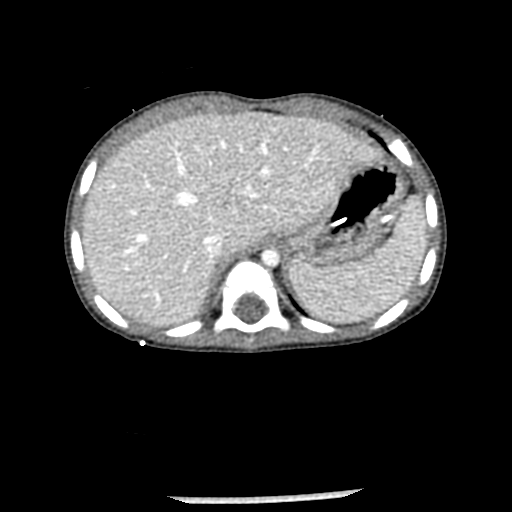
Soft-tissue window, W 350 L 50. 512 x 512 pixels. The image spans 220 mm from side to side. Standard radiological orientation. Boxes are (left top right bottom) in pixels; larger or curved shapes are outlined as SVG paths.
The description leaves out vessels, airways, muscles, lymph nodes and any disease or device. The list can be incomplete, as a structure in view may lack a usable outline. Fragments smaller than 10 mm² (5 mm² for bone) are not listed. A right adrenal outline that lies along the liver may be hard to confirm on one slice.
Pediatric CT, axial slice, boy, younger than 2 years, IV contrast given.
Anatomy:
- Liver: outline M230 112H269L334 122L383 155L354 164L324 207L299 229L282 236L269 232L248 247L219 258L213 267L204 301L192 318L165 328L144 324L117 309L94 285L81 231L82 213L90 188L107 158L150 128L177 118Z; about 71.5 cm² on this slice
- Spinal canal: (234 294 266 322)
- Esophagus: (262 234 278 247)
- Stomach: outline M373 160H387L398 165L407 183L406 194L377 218L382 242L376 248L356 259L327 264L311 263L279 248L281 238L304 228L324 210L356 165Z; about 13.2 cm² on this slice
- Spleen: outline M410 194L421 198L426 242L421 263L408 289L388 307L361 321L332 323L309 312L290 284L288 268L291 260L330 266L369 255L389 237Z; about 15.7 cm² on this slice
- Large intestine: (379 201 403 236)
- Skeleton: (71 231 83 269); (80 162 96 194); (95 295 126 327); (167 321 200 336); outline M242 262L256 264L269 275L272 287L275 290L279 313L287 323L286 329L277 326H267L257 331H243L235 327H226L220 330L215 328L217 321L223 314V289L226 286L227 278L231 271Z with a hole M252 290L266 302L270 310L258 322L248 325L236 317L232 313L231 308L241 294Z; (302 318 333 332); (374 300 407 327); (389 139 411 165); (420 249 435 283); (426 195 437 226)
- Outer skin contour: outline M198 90H217L257 98L300 92L327 94L374 112L402 132L427 163L445 212V257L439 280L427 304L398 327L372 339L333 347L263 353L162 349L137 343L101 325L78 296L64 251L66 206L78 169L96 142L132 112L168 96Z